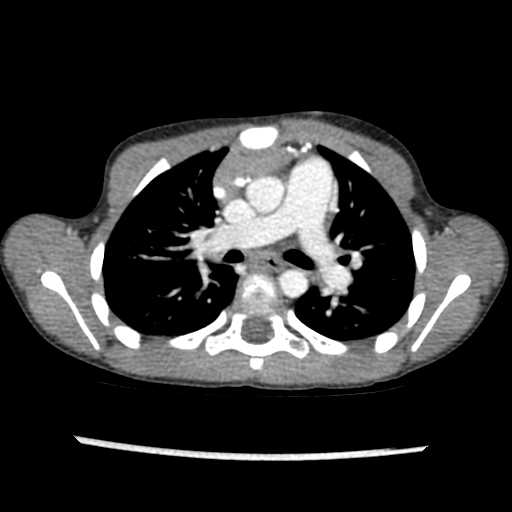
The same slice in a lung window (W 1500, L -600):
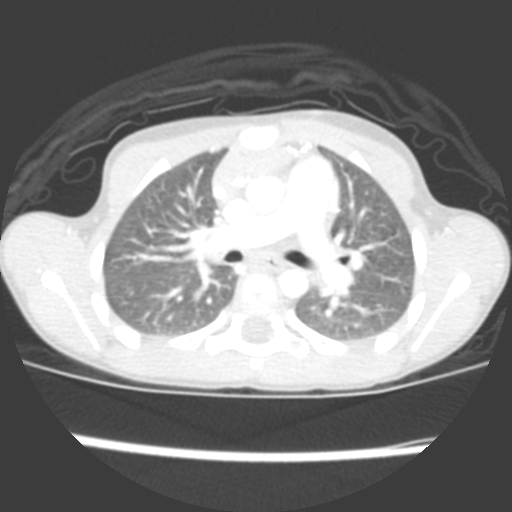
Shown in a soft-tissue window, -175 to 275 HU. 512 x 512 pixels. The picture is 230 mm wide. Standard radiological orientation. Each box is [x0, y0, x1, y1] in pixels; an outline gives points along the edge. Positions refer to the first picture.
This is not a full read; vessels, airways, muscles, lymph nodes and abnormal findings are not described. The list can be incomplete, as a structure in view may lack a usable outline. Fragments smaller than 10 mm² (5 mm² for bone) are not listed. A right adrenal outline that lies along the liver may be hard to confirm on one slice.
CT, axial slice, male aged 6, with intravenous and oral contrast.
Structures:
| Organ or tissue | Where |
|---|---|
| Vertebral canal | [242, 317, 271, 341] |
| Right lung | outline 223,148 225,153 211,179 211,192 217,205 213,219 211,223 201,224 192,230 186,246 190,250 189,258 206,283 210,279 211,264 219,263 231,250 241,253 241,260 231,265 237,276 233,296 217,316 202,327 171,335 143,333 116,315 107,301 103,263 108,240 126,208 157,176 196,154 |
| Left lung | outline 321,148 343,156 368,173 395,204 411,238 415,265 411,299 396,322 367,337 346,340 329,337 301,321 294,308 302,295 315,288 328,299 329,313 348,293 353,273 363,264 359,251 343,247 340,238 331,235 333,221 340,210 339,184 330,162 320,152 |
| Thymus | outline 275,146 283,150 286,154 286,160 282,164 268,163 254,166 245,171 227,186 217,186 214,184 214,176 221,161 232,150 266,149 |
| Esophagus | [254, 253, 285, 272] |
| Bone | outline 46,271 52,271 59,276 67,294 75,305 87,328 97,342 97,349 94,347 83,331 69,304 56,291 46,287 42,283 41,276; [90, 243, 103, 279]; [92, 293, 108, 325]; [114, 326, 139, 348]; outline 163,158 165,159 169,167 154,176 137,193 134,194 134,191 147,173; outline 222,312 225,312 226,320 221,326 209,333 209,336 215,337 223,334 230,327 233,315 244,314 245,317 240,328 241,338 249,344 264,344 274,336 273,323 270,317 277,315 282,319 283,326 291,334 307,342 308,351 301,358 285,350 275,351 262,356 261,368 254,369 250,366 250,359 253,357 237,349 224,349 211,355 206,350 207,336 192,349 182,349 170,343 175,338 208,326; [240, 127, 277, 149]; [242, 275, 274, 301]; outline 290,310 292,311 295,317 305,326 326,338 339,342 345,346 346,349 339,354 327,354 318,351 307,338 289,324 287,319 287,313; [349, 151, 369, 171]; [375, 332, 397, 353]; [407, 293, 425, 327]; outline 460,274 465,274 470,278 469,285 464,291 451,300 440,312 419,346 413,351 411,347 443,301 451,283; [412, 230, 426, 272] |
| Body surface (skin) | outline 298,111 345,114 389,133 409,152 427,188 437,200 482,218 510,247 509,277 479,325 459,346 425,367 376,385 351,389 274,391 186,387 129,379 64,353 36,331 1,280 1,231 31,214 76,216 87,211 99,195 111,154 119,144 138,132 192,119 |